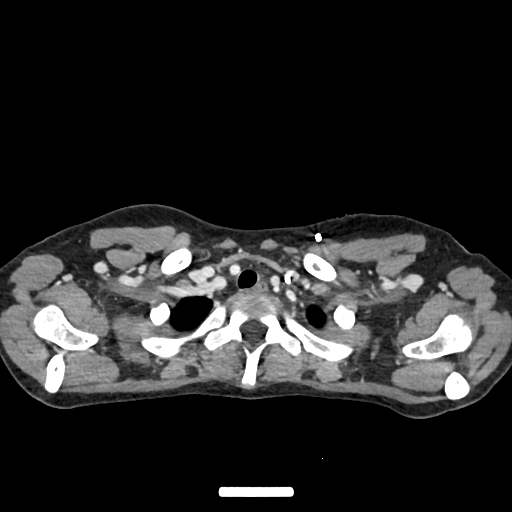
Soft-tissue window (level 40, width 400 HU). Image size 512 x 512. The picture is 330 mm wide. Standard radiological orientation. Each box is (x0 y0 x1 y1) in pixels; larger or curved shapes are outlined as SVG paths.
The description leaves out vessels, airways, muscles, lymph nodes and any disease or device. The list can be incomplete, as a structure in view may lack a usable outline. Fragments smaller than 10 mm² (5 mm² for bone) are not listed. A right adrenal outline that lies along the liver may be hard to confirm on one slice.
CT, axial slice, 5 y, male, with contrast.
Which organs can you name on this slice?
Spinal canal, right lung and esophagus.
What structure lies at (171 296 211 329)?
Right lung.
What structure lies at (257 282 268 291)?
Esophagus.
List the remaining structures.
- Spinal canal: (242 321 263 341)
- Bones: outline M48 306H56L74 328L95 335L97 338L96 342L84 350H70L65 349L44 337H41L35 330L34 318L42 309Z; (45 353 64 392); outline M218 307H222L224 309V317L221 324L218 327H214L201 335L186 339L178 347L177 352L173 355L167 357L159 356L146 349L142 344V341L144 339L152 337L170 339L187 338L191 336Z; (150 303 169 325); (161 248 191 274); outline M236 310L240 311L247 317L239 326L241 339H230L229 341L223 343L214 349H209L204 343L207 336L211 332H215L225 327L230 322V317Z; outline M269 314L273 315L277 320L279 326L299 343L300 351L296 355H294L283 347L279 342L267 343L259 353L254 383L252 385L248 383H243L242 378L244 375L246 362L248 358L246 350L251 354L258 347L266 342L268 326L261 320V318Z; outline M287 318L293 320L315 336L327 341L343 344L350 348L351 351L345 357L335 361H330L324 357L307 351L302 341L288 327L286 319Z; (304 253 336 280); (334 305 354 329); outline M449 315H456L462 320V324L469 328L471 339L469 344L463 350L428 359L410 357L404 353L403 348L408 344L424 340L433 335L444 319Z; (445 372 469 399)
- Skin surface: outline M139 204L170 206L215 224L250 230L299 226L354 213L399 215L439 228L510 275V371L477 401L423 418L408 417L372 403L305 395L260 399L176 395L74 408L47 405L25 391L1 363V265L29 246L70 226Z